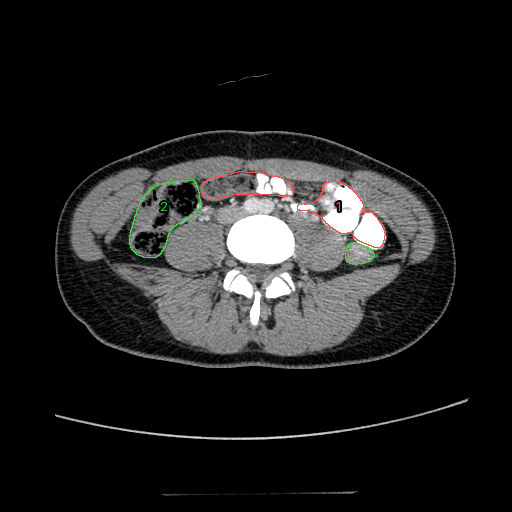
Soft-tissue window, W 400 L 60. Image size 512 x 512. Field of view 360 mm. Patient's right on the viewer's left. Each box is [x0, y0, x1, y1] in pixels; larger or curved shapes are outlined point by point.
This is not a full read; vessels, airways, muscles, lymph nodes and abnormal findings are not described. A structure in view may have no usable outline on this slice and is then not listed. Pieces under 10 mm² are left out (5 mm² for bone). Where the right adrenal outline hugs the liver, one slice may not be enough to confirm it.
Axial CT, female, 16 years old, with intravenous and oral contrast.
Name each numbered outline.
1: small intestine
2: large intestine
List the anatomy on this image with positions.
Small intestine: [200, 171, 293, 199]; outline 334,180 347,185 357,194 364,205 363,212 372,212 377,217 385,233 380,247 363,243 350,232 340,233 336,231 311,211 297,209 299,203 313,202 320,195 322,185 325,182; about 23.8 cm² on this slice
Large intestine: outline 186,180 196,182 200,198 197,211 169,231 165,246 159,255 143,257 136,254 130,247 129,235 136,210 144,195 158,184; [345, 242, 374, 264]; about 20.0 cm² on this slice
Skeleton: outline 231,270 236,270 240,274 245,276 252,286 252,292 255,293 257,291 260,294 260,313 256,324 253,324 250,321 250,310 254,302 254,294 253,293 248,297 234,291 227,290 223,285 226,274; outline 259,213 266,213 277,218 293,234 294,252 283,261 278,263 250,263 240,260 228,249 226,242 232,226 242,218; [266, 272, 293, 297]
Outer skin contour: outline 212,130 281,130 318,136 370,156 422,184 436,199 447,219 455,254 453,289 437,322 416,342 393,355 362,363 309,369 259,365 202,367 141,357 98,340 71,313 58,288 54,250 58,221 67,199 85,178 111,162 180,136